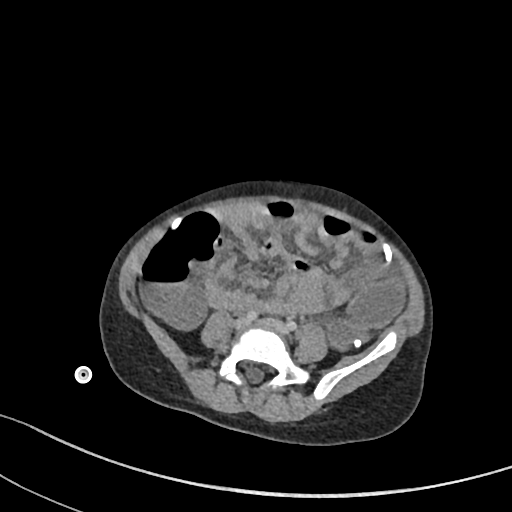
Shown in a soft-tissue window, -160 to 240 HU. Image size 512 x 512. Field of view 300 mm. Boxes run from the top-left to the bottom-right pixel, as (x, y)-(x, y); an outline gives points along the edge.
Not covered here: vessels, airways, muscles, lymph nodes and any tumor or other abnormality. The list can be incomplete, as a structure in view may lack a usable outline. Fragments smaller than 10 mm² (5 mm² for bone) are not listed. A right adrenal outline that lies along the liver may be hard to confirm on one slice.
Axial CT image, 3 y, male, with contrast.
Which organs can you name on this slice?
Large intestine and small intestine.
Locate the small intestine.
Outline (260, 200) (274, 219) (293, 218) (297, 211) (295, 205) (300, 203) (371, 232) (381, 242) (384, 259) (387, 262) (394, 260) (400, 273) (363, 283) (343, 305) (322, 313) (274, 314) (212, 307) (192, 270) (194, 264) (213, 261) (225, 244) (224, 226) (208, 208).
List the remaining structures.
Large intestine: outline (200, 209) (209, 211) (219, 220) (224, 241) (213, 259) (191, 265) (191, 273) (206, 298) (208, 311) (198, 327) (181, 331) (145, 309) (137, 279) (145, 254) (164, 230) (188, 212); (265, 200)-(295, 218); outline (394, 275) (402, 278) (406, 288) (406, 301) (402, 311) (366, 343) (345, 353) (334, 350) (326, 335) (326, 318) (332, 313) (343, 310) (351, 297) (363, 285)
Bones: outline (251, 330) (263, 330) (275, 334) (283, 343) (292, 363) (305, 372) (307, 378) (300, 383) (274, 385) (272, 381) (278, 374) (278, 370) (268, 363) (253, 359) (240, 359) (235, 364) (237, 382) (221, 374) (220, 370) (223, 362) (231, 354) (242, 336); outline (390, 333) (393, 333) (395, 335) (395, 344) (392, 349) (357, 367) (341, 377) (324, 397) (319, 399) (315, 396) (314, 392) (316, 387) (324, 376) (330, 372) (358, 362) (368, 355)
Skin surface: outline (250, 177) (296, 180) (344, 192) (379, 215) (402, 238) (417, 260) (431, 295) (431, 342) (419, 401) (408, 419) (392, 432) (375, 439) (332, 447) (307, 447) (273, 441) (227, 429) (155, 403) (127, 386) (110, 366) (100, 336) (99, 315) (106, 279) (120, 249) (142, 225) (170, 206) (213, 186)